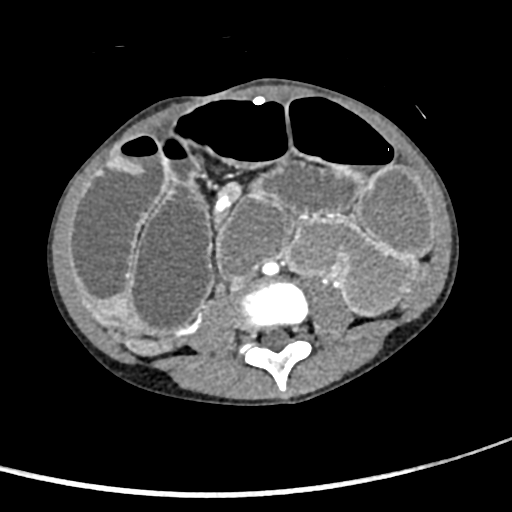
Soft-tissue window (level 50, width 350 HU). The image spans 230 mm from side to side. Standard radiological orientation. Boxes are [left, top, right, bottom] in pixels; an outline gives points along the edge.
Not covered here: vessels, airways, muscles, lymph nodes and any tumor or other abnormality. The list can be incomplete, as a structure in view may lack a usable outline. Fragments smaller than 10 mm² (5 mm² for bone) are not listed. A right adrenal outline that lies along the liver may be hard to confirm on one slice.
Pediatric CT, axial slice, 5 y, girl, contrast given.
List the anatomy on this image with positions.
The small intestine is at outline 308,94 334,98 376,126 392,142 397,159 415,171 429,198 433,213 431,246 418,262 411,282 392,307 375,315 357,313 344,301 336,278 297,273 280,256 265,261 242,279 226,279 219,271 213,246 211,289 195,316 173,329 160,331 149,327 124,295 100,300 79,287 69,257 72,214 87,181 120,142 139,134 155,136 181,114 207,100 286,99. Large intestine at outline 80,293 97,302 109,302 117,298 123,298 135,317 150,330 157,333 181,332 187,336 188,340 177,347 156,355 147,356 136,353 124,346 90,314 82,301; outline 424,262 426,262 427,264 427,273 425,283 420,293 408,308 403,311 399,311 398,306 401,298 414,283 419,268 421,264. Skeleton at outline 296,341 307,342 311,349 304,358 298,360 291,367 287,374 284,390 281,390 278,387 274,377 265,368 248,363 245,360 246,353 244,351 240,351 246,344 250,344 251,347 265,348 275,353 279,353 288,344; outline 276,283 292,284 301,291 307,305 305,316 297,323 278,322 264,325 252,323 250,321 251,317 246,312 243,302 248,295. Outer skin contour at outline 260,79 297,82 363,106 393,124 419,148 441,178 455,215 458,260 451,289 429,324 397,352 355,379 311,399 281,405 222,405 179,399 142,389 103,366 77,339 55,303 47,269 47,244 54,211 65,187 82,163 143,109 182,94 207,94.